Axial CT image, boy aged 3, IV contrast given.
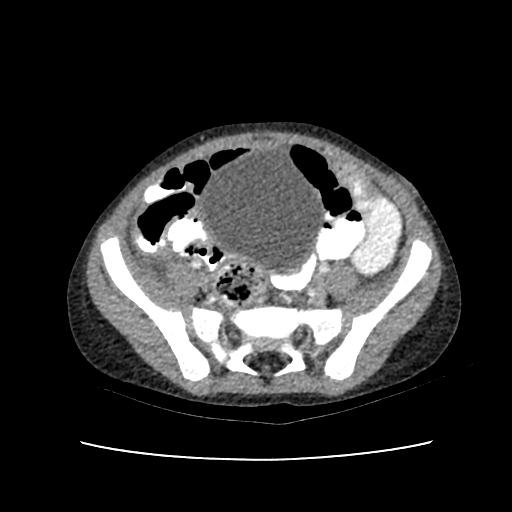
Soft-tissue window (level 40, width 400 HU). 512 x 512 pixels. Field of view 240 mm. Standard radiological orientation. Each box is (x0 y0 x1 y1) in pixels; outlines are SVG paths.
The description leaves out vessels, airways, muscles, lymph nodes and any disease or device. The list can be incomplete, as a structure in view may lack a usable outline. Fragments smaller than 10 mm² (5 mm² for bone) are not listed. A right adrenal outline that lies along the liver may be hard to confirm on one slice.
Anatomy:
Small intestine: outline M240 143H255L259 147L217 168L203 189L198 207L199 219L205 229L237 255L210 272L194 257L150 260L134 252L129 244L130 220L142 194L153 180L171 164Z; outline M293 141L310 144L343 160L373 181L396 205L402 216V236L397 258L385 272L367 279L349 261L329 259L318 266L311 283L303 291L287 293L272 287L270 272L299 268L307 261L323 217L320 196L290 157L288 147Z
Urinary bladder: outline M268 147L284 149L290 162L317 195L321 208L309 253L298 265L281 269L264 267L224 244L207 228L200 214L204 192L220 168Z
Large intestine: (210 258 269 308)
Bones: outline M113 237L118 240L119 250L128 271L149 300L164 310L181 313L190 343L206 359L209 367L207 375L201 379L193 381L184 377L175 354L159 328L114 283L105 266L100 247L106 240Z; outline M194 308L216 311L221 315L222 318L217 329V336L215 340V342L226 354L221 361L215 356L212 350V343L210 341L208 342L203 340L197 334L193 326V320L191 316Z; outline M248 343L250 344L251 349L242 358V361L255 372L254 375L246 372L233 371L227 366V362L230 359L229 354Z; outline M264 307L295 309L298 312L301 310L338 309L341 312V327L336 335L325 343L319 344L316 342L313 329L304 322L299 323L287 336L276 338L248 335L233 320L240 311Z; (276 344 304 375); outline M415 240L423 242L431 251L425 273L372 328L360 348L351 373L340 380L326 375V362L343 342L351 329L353 319L375 309L393 289L406 266Z
Skin surface: outline M274 121L310 124L335 132L373 154L415 187L445 240L459 283V318L445 349L430 366L402 383L347 401L307 407H224L195 403L128 385L100 372L80 351L72 334L67 306L72 268L96 220L142 168L181 140L217 126Z